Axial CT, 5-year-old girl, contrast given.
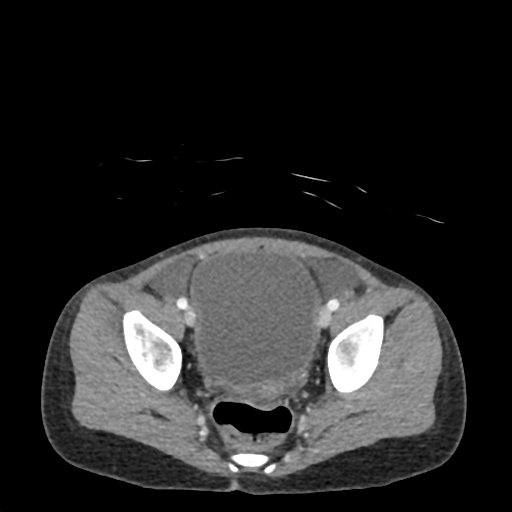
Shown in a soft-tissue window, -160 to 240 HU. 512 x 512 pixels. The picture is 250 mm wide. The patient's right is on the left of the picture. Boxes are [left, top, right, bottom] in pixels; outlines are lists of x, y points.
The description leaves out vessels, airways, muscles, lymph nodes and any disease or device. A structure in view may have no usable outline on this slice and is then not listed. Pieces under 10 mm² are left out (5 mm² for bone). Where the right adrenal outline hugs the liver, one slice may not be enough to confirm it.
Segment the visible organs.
[{"structure": "large intestine", "location": ["[161, 258, 190, 286]"]},
{"structure": "urinary bladder", "location": ["outline 246,250 282,252 306,268 317,297 316,336 309,361 297,373 250,387 226,388 215,383 202,367 190,284 196,267 206,258"]},
{"structure": "rectum", "location": ["outline 222,398 244,400 260,406 285,403 293,413 293,424 283,442 273,449 266,451 233,449 225,443 210,416 212,402"]},
{"structure": "uterus and cervix", "location": ["[253, 382, 285, 398]"]},
{"structure": "bones", "location": ["outline 133,310 137,310 147,320 169,335 180,349 181,365 179,373 173,385 166,390 158,389 147,381 135,366 128,352 123,319 128,312", "[233, 454, 266, 466]", "outline 369,315 379,316 383,323 377,364 361,386 350,392 341,392 334,386 328,369 330,345 346,328"]},
{"structure": "skin surface", "location": ["outline 245,227 293,229 332,240 406,277 436,302 449,322 459,348 466,392 463,432 455,450 443,463 419,475 366,489 308,495 247,495 140,487 88,472 58,454 44,429 41,386 50,338 70,298 95,278 171,246 212,232"]}]